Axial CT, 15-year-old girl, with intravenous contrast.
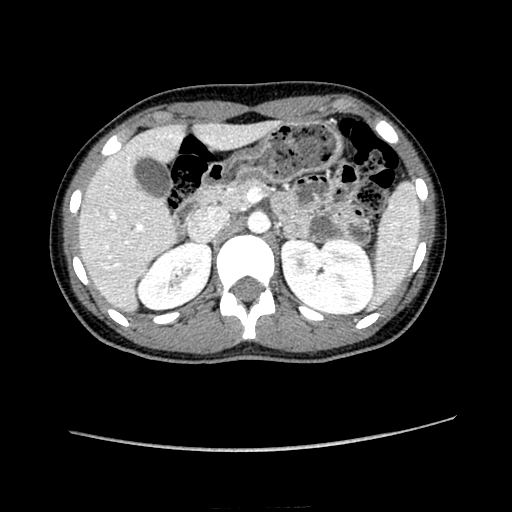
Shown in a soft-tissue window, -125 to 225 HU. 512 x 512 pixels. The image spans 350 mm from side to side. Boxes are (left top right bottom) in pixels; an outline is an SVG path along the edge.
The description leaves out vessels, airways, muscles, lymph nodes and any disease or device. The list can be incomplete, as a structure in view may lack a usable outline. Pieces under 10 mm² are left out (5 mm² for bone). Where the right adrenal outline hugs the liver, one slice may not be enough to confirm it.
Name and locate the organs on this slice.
Liver: outline M169 125L186 127L174 156L165 161L152 153H140L133 159L130 170L141 192L168 209L175 241L139 272L134 284L137 307L133 311H124L101 294L84 263L79 235L82 202L90 181L103 163L138 134Z; outline M280 120L257 139L244 145L227 149H218L207 145L195 134L193 130V126L197 123L251 125Z. The gallbladder is at outline M143 154L155 156L160 159L167 169L170 179V188L168 193L164 197L154 198L149 196L140 188L136 182L133 174V164L137 157Z. Right kidney at outline M188 243L204 244L210 249L209 272L202 289L190 300L174 307L153 309L144 305L137 294L141 273L163 253Z. Large intestine at outline M188 132L192 133L211 150L214 158L201 175L197 188L174 210H171L165 202L172 188L170 170L182 140Z; outline M346 117H357L364 120L376 134L397 151L400 158L395 179L377 217L354 199L362 176L353 164L354 151L338 128L339 121Z. Duodenum: outline M213 163L222 164L227 171L238 176L239 180L232 185L204 189L202 192V202L188 217L185 226V232L183 235H180L174 225V213L184 202L199 191L202 184V178Z. Pancreas at outline M247 179H257L262 182L265 186L264 189L258 185H253L247 190L245 194V199L250 203V206L248 208L236 211L227 209L220 203H206L204 201L205 190L228 188Z. Stomach at outline M310 121L330 126L342 141L339 156L325 169L302 173L284 182H268L255 176L243 177L226 167L225 162L232 154L253 147L275 127Z. Spinal canal: outline M246 276L254 278L260 285L258 295L252 299L240 298L236 295L233 289L236 282L239 279Z. Small intestine at outline M341 163L349 164L357 173L359 180L352 201L363 213L369 227L368 242L365 245L348 239L318 242L287 233L272 209L271 194L288 190L296 180L306 175L329 177Z. Left kidney at outline M291 240H306L318 249L331 240H345L358 245L367 255L372 273L373 290L366 304L354 313H331L297 297L286 282L282 265V247Z. The left adrenal gland is at (284 235 295 238). Spleen at outline M404 182L412 184L418 205V235L413 255L402 279L390 295L375 308L367 310L375 290L374 258L380 222L392 192Z. Skeleton at (69 190 81 212); outline M75 257L79 259L86 273L88 281L85 284L77 276L73 268V259Z; outline M113 136L116 137L121 146L115 153L106 155L102 152V150L108 140Z; (108 309 128 326); (153 312 178 324); outline M242 235H251L263 240L270 248L274 262L273 273L266 286L256 278L244 275L227 290L233 294L237 303L247 314L259 301L260 294L267 289L270 291L274 311L261 315L256 320L253 338L242 336L244 326L238 317L223 315L220 311L224 287L218 274L217 256L228 240Z; outline M302 305L321 314L323 318L320 320H311L307 318L299 309V307Z; (356 313 379 328); outline M381 121H384L393 129L397 136L396 141L389 142L378 132L376 126Z; outline M422 242L425 244V254L417 269L413 271L412 266L415 252Z; (415 178 427 200). Outer skin contour at outline M284 80L331 82L365 92L406 127L429 158L443 193L447 235L437 280L418 316L404 332L381 347L320 363L253 360L170 363L141 357L99 340L71 310L56 281L50 259L52 209L62 178L75 155L112 119L154 94L200 84L252 85Z.